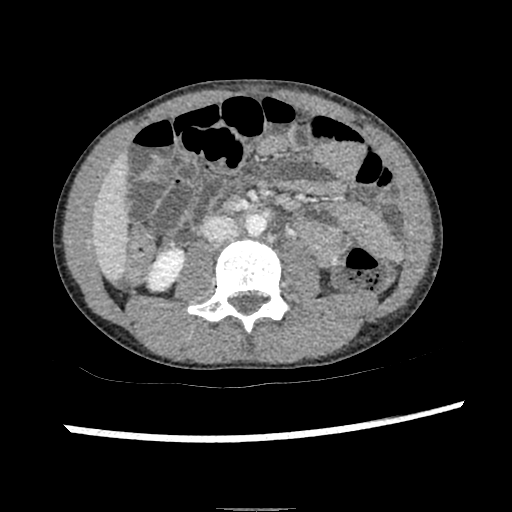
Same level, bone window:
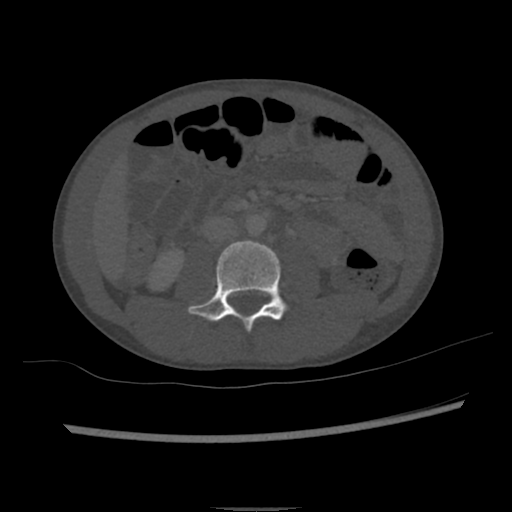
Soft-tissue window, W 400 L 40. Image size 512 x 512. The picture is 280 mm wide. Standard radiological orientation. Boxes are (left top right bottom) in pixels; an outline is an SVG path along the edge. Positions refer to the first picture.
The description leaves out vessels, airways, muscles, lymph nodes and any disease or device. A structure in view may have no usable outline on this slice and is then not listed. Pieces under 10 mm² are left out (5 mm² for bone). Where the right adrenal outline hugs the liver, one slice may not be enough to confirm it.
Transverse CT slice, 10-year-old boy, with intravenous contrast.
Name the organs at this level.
Liver, large bowel, small bowel, right kidney, vertebral canal and duodenum.
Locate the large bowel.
Outline M134 227L146 229L153 235L156 242V252L145 277L134 288L136 292L129 293L118 290L112 284L113 282L119 281L125 273L128 236Z; outline M357 246L378 260L393 266L395 279L386 290L380 293H374L366 290L340 292L335 289L331 279L332 270L343 260L345 254L350 249Z.
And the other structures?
- Liver: outline M122 152L126 155L127 163L125 262L123 274L115 280H110L102 270L94 248L92 215L102 183L113 162Z
- Small bowel: outline M238 94L276 96L304 110L340 120L377 150L393 172L401 195L405 250L400 263L381 259L360 245L362 235L359 231L350 230L345 236L344 253L333 256L329 266L318 267L312 252L298 235L293 218L310 204L345 202L349 196L285 191L266 179L247 189L245 197L232 192L215 210L205 214L201 220V235L187 246L171 245L159 250L156 236L148 228L133 225L128 230L129 161L126 148L132 137L152 122Z with a hole M284 150L294 153L283 160L260 164L252 156L254 151L264 155Z
- Right kidney: outline M171 247H178L183 250L184 261L182 267L170 287L160 292H152L147 288L146 285L150 267L156 260V256L159 252Z
- Vertebral canal: outline M244 295H257L261 298V305L259 308L248 315L239 313L236 308L229 302L231 298L240 297Z
- Duodenum: (274 210 284 221)
- Bone: outline M244 240L264 244L279 260V295L287 306L280 319L259 317L254 320L248 331L242 320L233 315L211 321L189 313V306L202 304L215 293L216 266L223 250L232 242Z with a hole M248 289L269 294L271 299L256 312L243 316L228 303L227 297Z
- Body surface (skin): outline M216 80H282L329 90L380 118L418 160L439 207L441 256L433 282L420 305L385 339L347 359L316 367L185 369L152 361L121 346L97 328L71 299L56 264L53 227L60 194L75 163L89 144L124 114L177 88Z